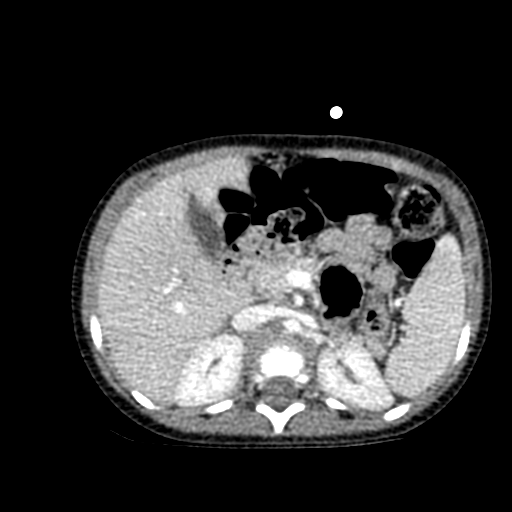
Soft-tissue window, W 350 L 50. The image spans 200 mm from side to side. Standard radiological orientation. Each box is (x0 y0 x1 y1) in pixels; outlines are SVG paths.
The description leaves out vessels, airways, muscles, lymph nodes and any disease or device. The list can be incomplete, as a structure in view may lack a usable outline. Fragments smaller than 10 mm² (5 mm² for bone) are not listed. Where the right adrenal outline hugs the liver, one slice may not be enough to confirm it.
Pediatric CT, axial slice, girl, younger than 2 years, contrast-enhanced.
On this slice:
Liver: outline M232 156H240L248 164L247 189L219 183L215 186L212 203L198 190H190L183 197L180 215L200 257L218 276L238 285L243 305L225 323L206 333L193 346L177 374L171 401L164 404L146 395L124 375L108 346L99 308V284L106 251L121 217L145 191L173 174Z
Right kidney: outline M219 334L236 336L242 343V362L236 384L224 398L218 401L197 407L177 404L174 395L188 359L202 340Z
Gallbladder: outline M192 192L197 193L202 198L221 225L226 250L223 256L219 259L212 260L207 258L187 227L183 208L186 200Z
Large bowel: outline M309 156L378 164L427 182L440 193L452 224L436 239L414 279H405L393 263L390 250L396 239V230L378 215H357L332 223L295 245L246 263L231 275L220 271L218 264L227 255L228 243L224 215L217 199L218 188L226 186L246 193L250 188L249 172L252 168L258 165L281 167Z; (357 292 390 335)
Duodenum: (242 262 267 302)
Pancreas: outline M289 256H298L312 259L315 262V269L313 271H306L296 267L288 269L285 272L284 277L287 284L291 288L290 294L283 300H272L270 298V293L268 290L258 281V273L264 264Z; (339 331 386 357)
Vertebral canal: (262 377 295 408)
Small bowel: outline M359 217L373 218L389 229L391 238L384 254L396 281L382 295L370 289L354 319L345 327H335L320 316L314 305L315 284L323 258L312 243L322 232Z
Left kidney: outline M344 342H353L368 351L394 397L389 407L381 410L357 407L331 395L322 387L316 372L319 353L324 348L338 350Z
Spleen: outline M446 234L455 236L461 251L465 296L461 330L440 375L421 392L401 395L386 378L388 354L403 334L401 312L404 301L438 241Z
Bone: (90 316 101 347); (132 390 154 408); (207 400 231 413); (256 403 304 432); (260 346 307 382); (326 398 345 409); (384 404 408 420); (455 325 469 360)
Body surface (skin): outline M250 132L347 134L412 146L446 163L463 180L475 199L487 233L492 262L493 295L487 337L469 377L456 396L405 437L343 448L214 449L180 446L126 417L107 399L88 372L72 328L71 274L74 251L84 226L104 192L124 169L156 150L207 136Z